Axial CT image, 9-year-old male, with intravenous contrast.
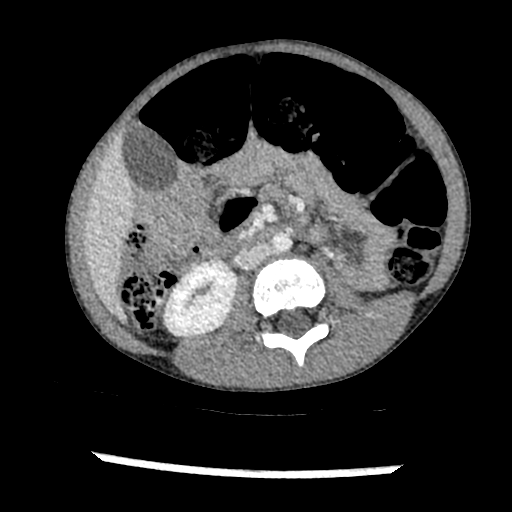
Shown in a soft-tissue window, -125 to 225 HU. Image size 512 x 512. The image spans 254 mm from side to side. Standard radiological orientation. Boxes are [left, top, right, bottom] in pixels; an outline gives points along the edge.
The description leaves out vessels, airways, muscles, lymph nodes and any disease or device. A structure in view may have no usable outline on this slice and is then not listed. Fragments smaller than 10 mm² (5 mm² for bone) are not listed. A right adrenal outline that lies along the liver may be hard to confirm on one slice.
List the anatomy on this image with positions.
| Organ or tissue | Where |
|---|---|
| Liver | outline 117,135 119,162 131,191 131,209 119,250 115,282 117,301 125,323 118,321 97,295 90,279 84,249 84,224 90,189 |
| Large intestine | outline 131,221 140,221 146,228 146,241 142,252 144,262 150,267 168,267 181,274 165,300 158,328 143,334 133,330 118,296 119,261; outline 274,50 321,58 375,81 392,95 434,156 446,183 449,215 435,267 421,284 403,285 390,277 386,259 397,243 397,230 376,220 364,202 340,190 313,153 306,153 309,158 305,162 292,164 252,133 240,150 217,163 208,167 190,165 180,160 161,135 135,118 155,93 203,62 237,52 |
| Gallbladder | outline 131,123 141,124 154,132 175,153 179,163 179,174 176,182 168,190 156,194 144,193 128,179 120,156 120,138 124,129 |
| Small intestine | outline 253,134 290,165 304,164 310,159 308,153 313,154 338,190 363,203 373,219 396,231 395,243 387,251 384,261 385,272 396,287 377,293 355,289 321,251 289,226 238,250 229,259 206,259 184,272 167,265 151,266 146,262 147,225 142,220 130,218 133,191 149,196 165,194 178,183 181,164 212,167 241,151 |
| Right kidney | outline 211,260 225,262 237,275 237,286 228,315 213,331 193,337 177,337 166,329 163,322 168,298 186,272 200,263 |
| Skeleton | outline 293,259 302,260 314,269 322,281 323,296 314,306 296,305 289,309 284,307 265,316 256,309 254,303 254,286 257,277 269,264 278,260; outline 320,324 325,324 328,328 328,332 324,337 315,341 306,349 303,362 301,365 298,363 295,356 289,350 282,347 269,348 263,342 262,335 266,333 283,334 296,340 306,332 |
| Outer skin contour | outline 261,42 303,42 327,48 354,60 419,100 447,133 463,167 469,192 469,236 461,265 442,298 396,348 372,366 345,379 314,387 270,392 226,391 195,385 157,371 122,353 96,331 82,311 70,282 65,256 65,218 74,182 86,157 118,115 155,80 197,56 |